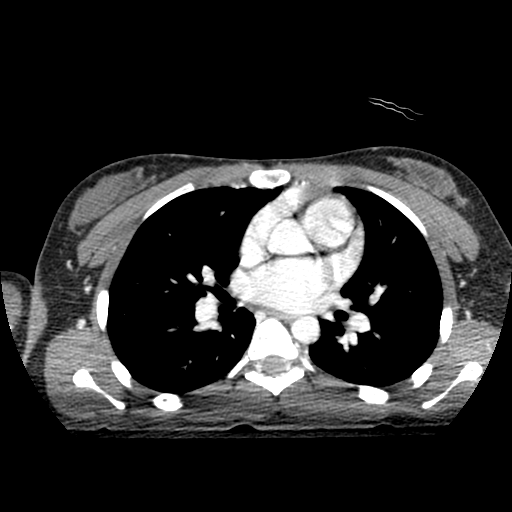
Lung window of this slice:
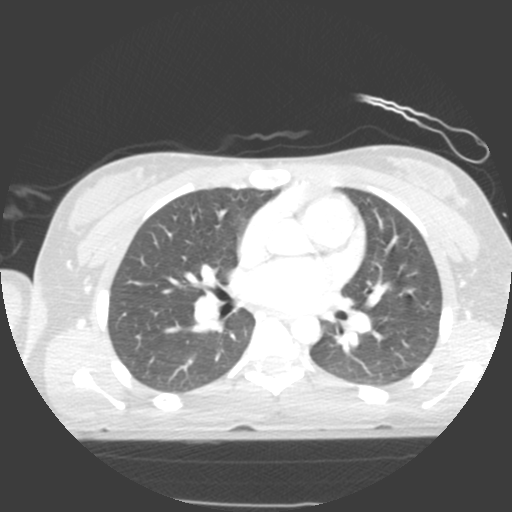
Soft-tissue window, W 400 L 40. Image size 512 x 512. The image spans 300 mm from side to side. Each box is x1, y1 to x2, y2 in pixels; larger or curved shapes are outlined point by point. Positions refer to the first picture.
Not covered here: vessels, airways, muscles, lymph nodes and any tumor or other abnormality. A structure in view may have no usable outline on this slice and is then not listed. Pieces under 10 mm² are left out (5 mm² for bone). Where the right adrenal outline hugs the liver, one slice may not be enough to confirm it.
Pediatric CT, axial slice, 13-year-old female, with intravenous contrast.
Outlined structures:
Spinal canal: x1=263 y1=355 x2=288 y2=376
Right lung: outline [212, 188, 255, 188, 272, 190, 276, 194, 247, 221, 237, 241, 237, 263, 227, 273, 225, 281, 220, 281, 216, 276, 217, 269, 207, 263, 201, 265, 199, 278, 190, 271, 184, 274, 192, 287, 203, 292, 193, 303, 194, 323, 189, 329, 198, 333, 222, 332, 224, 321, 220, 307, 224, 303, 223, 295, 233, 301, 232, 312, 243, 308, 255, 322, 240, 357, 222, 375, 185, 391, 162, 391, 139, 381, 117, 355, 108, 332, 110, 288, 134, 236, 154, 213, 180, 196]
Left lung: outline [346, 188, 368, 192, 401, 213, 421, 235, 439, 278, 441, 311, 435, 344, 408, 375, 390, 383, 350, 381, 327, 371, 310, 355, 310, 349, 324, 332, 325, 322, 340, 327, 339, 331, 335, 327, 333, 337, 347, 355, 364, 334, 370, 333, 378, 341, 382, 338, 372, 328, 370, 316, 355, 308, 354, 301, 342, 292, 360, 267, 366, 252, 366, 226, 358, 208, 343, 191] with a hole [379, 279, 390, 287, 369, 308, 365, 304, 371, 292, 367, 282, 373, 285]
Heart: outline [291, 186, 301, 188, 303, 205, 327, 195, 341, 195, 354, 208, 362, 226, 363, 249, 359, 263, 342, 285, 336, 301, 321, 314, 296, 315, 233, 297, 227, 289, 231, 274, 240, 264, 241, 243, 253, 216]
Esophagus: x1=266 y1=310 x2=293 y2=320
Right breast: outline [143, 164, 155, 164, 163, 167, 167, 171, 166, 176, 163, 180, 142, 189, 108, 211, 84, 235, 75, 236, 68, 231, 68, 214, 87, 187, 102, 176]
Left breast: outline [387, 154, 417, 158, 440, 167, 459, 184, 467, 197, 468, 207, 464, 210, 455, 209, 434, 195, 399, 179, 389, 170, 384, 161, 384, 156]
Bones: outline [82, 368, 88, 371, 94, 383, 102, 392, 90, 387, 80, 387, 74, 383, 72, 379, 74, 374, 79, 369]; x1=96 y1=290 x2=108 y2=329; outline [106, 394, 113, 399, 121, 402, 123, 404, 123, 407, 121, 409, 117, 407, 105, 395]; outline [113, 361, 118, 361, 127, 370, 130, 376, 130, 385, 128, 387, 124, 385, 113, 372, 111, 367]; outline [187, 184, 191, 184, 193, 188, 170, 199, 149, 215, 144, 217, 146, 212, 158, 200]; x1=154 y1=394 x2=181 y2=410; outline [268, 318, 276, 319, 285, 328, 292, 343, 297, 344, 298, 346, 297, 356, 293, 359, 285, 361, 281, 356, 275, 354, 267, 355, 262, 359, 249, 359, 236, 373, 229, 377, 231, 371, 247, 355, 257, 325]; outline [257, 364, 259, 364, 260, 366, 258, 372, 264, 376, 270, 376, 274, 378, 287, 372, 287, 364, 289, 364, 289, 367, 291, 369, 293, 367, 302, 369, 303, 375, 275, 395, 269, 390, 245, 377, 245, 374, 247, 372, 258, 371, 258, 368, 256, 366]; x1=250 y1=169 x2=289 y2=187; x1=301 y1=358 x2=312 y2=369; x1=359 y1=386 x2=387 y2=404; outline [369, 187, 373, 187, 388, 193, 408, 207, 422, 223, 425, 229, 425, 233, 424, 234, 398, 208, 380, 195, 369, 189]; x1=412 y1=363 x2=431 y2=387; outline [446, 391, 446, 393, 440, 399, 429, 407, 425, 408, 422, 406, 425, 402, 432, 400]; x1=440 y1=308 x2=452 y2=342; outline [472, 361, 477, 362, 481, 366, 481, 371, 478, 376, 474, 380, 465, 379, 460, 381, 448, 389, 465, 366, 465, 363]
Skin surface: outline [381, 146, 416, 148, 456, 166, 481, 191, 511, 243, 510, 289, 495, 346, 482, 377, 444, 427, 68, 428, 56, 416, 29, 375, 16, 346, 6, 313, 1, 276, 6, 271, 29, 276, 34, 271, 58, 207, 82, 179, 117, 160, 156, 153, 282, 159, 317, 157]